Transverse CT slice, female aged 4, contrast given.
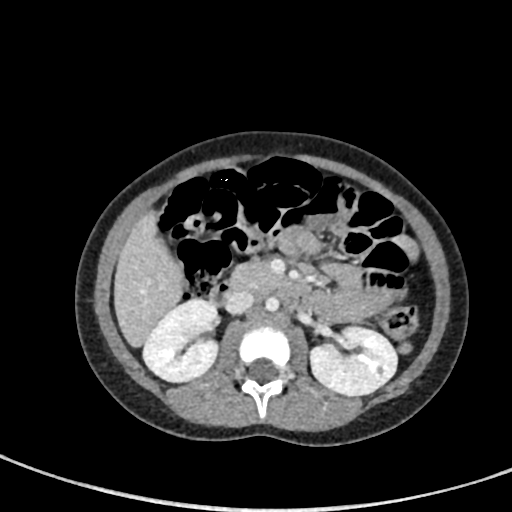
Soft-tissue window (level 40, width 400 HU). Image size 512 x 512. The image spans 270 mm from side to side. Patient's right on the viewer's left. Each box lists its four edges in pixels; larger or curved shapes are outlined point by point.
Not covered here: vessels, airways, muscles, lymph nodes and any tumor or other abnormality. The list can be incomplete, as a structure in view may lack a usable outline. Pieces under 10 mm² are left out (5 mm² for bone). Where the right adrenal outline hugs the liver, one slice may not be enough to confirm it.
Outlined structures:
[{"structure": "liver", "location": ["outline (151, 211) (155, 214) (155, 232) (181, 274) (182, 289) (177, 302) (156, 322) (143, 342) (133, 346) (125, 338) (116, 313) (116, 268) (129, 233)"], "area": "area 16.3 cm²"},
{"structure": "right kidney", "location": ["outline (195, 299) (205, 300) (215, 307) (215, 322) (211, 329) (186, 342) (181, 347) (179, 355) (182, 356) (195, 343) (208, 340) (217, 343) (217, 355) (210, 367) (194, 379) (179, 383) (170, 382) (147, 366) (142, 350) (154, 327) (168, 312)"], "area": "area 12.4 cm²"},
{"structure": "small bowel", "location": ["outline (280, 154) (306, 162) (327, 174) (365, 185) (395, 205) (404, 231) (417, 242) (420, 252) (417, 263) (405, 274) (407, 295) (401, 303) (387, 305) (365, 321) (337, 325) (320, 320) (311, 307) (302, 311) (287, 308) (287, 302) (296, 296) (296, 289) (282, 282) (284, 276) (304, 279) (313, 289) (333, 294) (338, 283) (325, 275) (319, 264) (324, 260) (352, 266) (361, 264) (359, 256) (350, 256) (339, 250) (340, 237) (326, 226) (311, 232) (327, 246) (308, 260) (294, 259) (280, 251) (241, 255) (220, 237) (202, 240) (184, 236) (172, 250) (161, 238) (156, 226) (157, 214) (174, 186) (220, 168) (245, 168)"], "area": "area 67.4 cm²"},
{"structure": "large bowel", "location": ["outline (182, 239) (195, 239) (201, 242) (220, 239) (230, 247) (233, 253) (233, 265) (211, 286) (206, 297) (194, 297) (180, 301) (183, 293) (184, 278) (178, 264) (175, 247)", "left=376, top=305, right=420, bottom=341"], "area": "area 10.7 cm²"},
{"structure": "duodenum", "location": ["left=210, top=280, right=231, bottom=305", "left=277, top=287, right=294, bottom=299"], "area": "area 1.7 cm²"},
{"structure": "pancreas", "location": ["left=230, top=262, right=281, bottom=295"], "area": "area 3.7 cm²"},
{"structure": "vertebral canal", "location": ["left=249, top=359, right=276, bottom=383"]},
{"structure": "left kidney", "location": ["outline (349, 326) (367, 328) (379, 333) (391, 344) (397, 356) (396, 369) (391, 378) (375, 391) (364, 395) (344, 395) (330, 389) (314, 376) (310, 364) (311, 350) (323, 344) (332, 346) (343, 359) (359, 354) (363, 347) (361, 345) (350, 347) (342, 336) (342, 330)"], "area": "area 11.6 cm²"},
{"structure": "spleen", "location": ["left=396, top=341, right=412, bottom=354"]},
{"structure": "bone", "location": ["left=240, top=327, right=289, bottom=367", "outline (278, 379) (282, 381) (281, 390) (279, 393) (272, 394) (267, 399) (265, 415) (261, 417) (258, 411) (256, 401) (253, 396) (245, 392) (242, 389) (242, 386) (247, 380) (252, 380) (258, 385) (263, 386)"]},
{"structure": "body surface (skin)", "location": ["outline (254, 130) (317, 134) (374, 154) (400, 172) (429, 200) (457, 243) (467, 277) (469, 298) (467, 327) (459, 355) (434, 396) (414, 415) (388, 431) (332, 446) (297, 445) (268, 437) (226, 441) (182, 439) (155, 429) (127, 411) (105, 389) (86, 359) (76, 325) (76, 274) (84, 245) (103, 210) (131, 181) (179, 150) (216, 136)"]}]